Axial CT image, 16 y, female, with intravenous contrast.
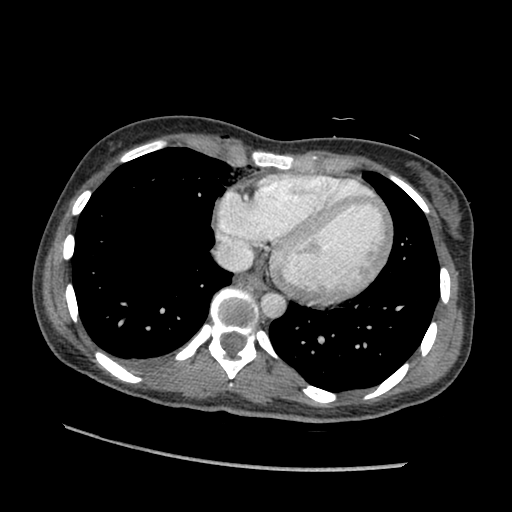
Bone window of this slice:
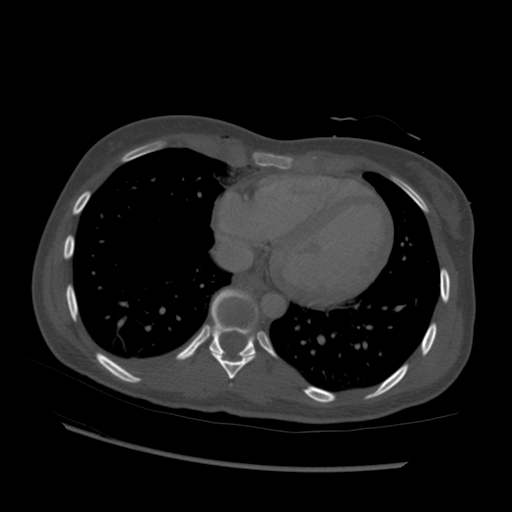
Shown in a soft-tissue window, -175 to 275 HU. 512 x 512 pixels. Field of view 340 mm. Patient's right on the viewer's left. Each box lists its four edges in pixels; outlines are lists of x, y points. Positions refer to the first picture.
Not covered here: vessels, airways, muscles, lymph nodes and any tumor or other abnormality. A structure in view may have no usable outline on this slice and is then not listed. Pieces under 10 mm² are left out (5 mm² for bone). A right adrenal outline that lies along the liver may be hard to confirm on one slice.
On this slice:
- Spinal canal: outline (226, 332) (236, 332) (243, 336) (244, 346) (241, 350) (237, 352) (229, 352) (222, 347) (220, 339) (221, 336)
- Right lung: outline (169, 147) (189, 148) (221, 160) (230, 168) (225, 188) (213, 205) (210, 225) (214, 242) (209, 252) (221, 268) (231, 273) (231, 281) (213, 294) (204, 322) (182, 345) (153, 357) (119, 357) (97, 345) (80, 318) (71, 273) (76, 226) (92, 194) (117, 167)
- Left lung: outline (366, 172) (374, 172) (392, 182) (423, 213) (439, 268) (439, 294) (419, 344) (393, 372) (374, 385) (331, 391) (311, 383) (276, 352) (270, 338) (270, 325) (285, 314) (291, 303) (326, 315) (331, 310) (356, 310) (360, 305) (356, 298) (388, 263) (394, 245) (394, 220) (382, 196) (363, 177) with a hole (399, 303) (406, 305) (395, 312) (393, 309) with a hole (319, 333) (326, 339) (322, 346) (315, 339) with a hole (364, 339) (368, 348) (357, 350) (353, 344)
- Heart: outline (264, 171) (299, 171) (354, 179) (375, 190) (391, 218) (392, 242) (385, 262) (367, 286) (341, 301) (309, 306) (291, 298) (273, 284) (265, 251) (242, 271) (230, 271) (217, 263) (212, 250) (216, 245) (214, 218) (218, 200) (243, 179)
- Esophagus: outline (238, 273) (248, 273) (257, 277) (263, 282) (266, 289) (251, 288) (235, 284) (233, 282) (233, 276)
- Left breast: outline (358, 141) (377, 142) (405, 150) (443, 170) (459, 187) (469, 207) (472, 221) (472, 236) (469, 244) (458, 248) (450, 246) (446, 241) (438, 214) (422, 190) (398, 171) (354, 151) (352, 144)
- Bones: left=63, top=235, right=73, bottom=259; outline (68, 285) (70, 285) (73, 290) (77, 305) (77, 314) (75, 321) (70, 315) (65, 297) (65, 292); outline (85, 191) (88, 191) (90, 195) (82, 209) (78, 213) (74, 214) (72, 212) (73, 205) (79, 196); outline (98, 352) (121, 366) (132, 375) (140, 378) (140, 380) (137, 382) (128, 382) (115, 376) (99, 363) (96, 358) (96, 354); outline (159, 141) (164, 143) (158, 148) (126, 161) (121, 160) (121, 158) (128, 152) (141, 146); outline (225, 289) (244, 292) (249, 296) (250, 300) (237, 297) (224, 299) (218, 306) (217, 313) (220, 321) (227, 327) (249, 327) (251, 330) (247, 334) (235, 330) (221, 333) (219, 341) (225, 352) (223, 357) (231, 361) (239, 360) (241, 357) (238, 353) (244, 348) (248, 337) (252, 335) (254, 337) (259, 331) (262, 331) (266, 335) (276, 356) (274, 357) (265, 350) (255, 336) (253, 340) (256, 352) (255, 357) (246, 363) (232, 378) (228, 377) (225, 370) (210, 352) (209, 346) (213, 339) (211, 334) (196, 348) (192, 355) (182, 360) (176, 358) (205, 325) (211, 327) (214, 324) (211, 315) (212, 302); outline (256, 152) (273, 154) (275, 156) (290, 157) (292, 161) (290, 166) (286, 169) (282, 169) (275, 165) (262, 166) (257, 164) (253, 157) (254, 153); outline (308, 386) (313, 386) (329, 392) (333, 394) (335, 398) (330, 402) (317, 402) (309, 397) (303, 391); outline (405, 364) (408, 365) (407, 371) (395, 385) (379, 395) (367, 399) (365, 398) (368, 394) (374, 392) (385, 380); outline (391, 176) (394, 176) (401, 180) (416, 192) (424, 201) (428, 211) (424, 211) (391, 178); outline (432, 323) (434, 323) (437, 328) (436, 336) (429, 351) (425, 355) (422, 355) (421, 343) (428, 328); outline (442, 268) (444, 268) (447, 271) (450, 278) (450, 295) (446, 302) (443, 301) (440, 291) (440, 272)
- Skin surface: outline (159, 116) (211, 118) (276, 140) (329, 137) (371, 140) (414, 152) (445, 172) (459, 187) (471, 211) (471, 271) (475, 300) (469, 353) (450, 384) (426, 401) (382, 417) (318, 425) (169, 407) (108, 387) (61, 361) (40, 330) (32, 297) (34, 263) (46, 224) (71, 175) (96, 143) (123, 126)